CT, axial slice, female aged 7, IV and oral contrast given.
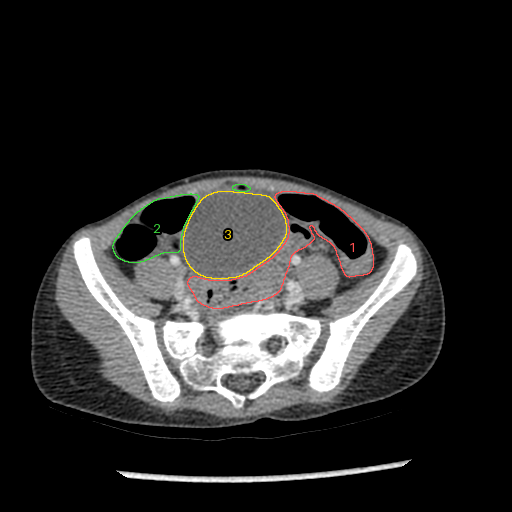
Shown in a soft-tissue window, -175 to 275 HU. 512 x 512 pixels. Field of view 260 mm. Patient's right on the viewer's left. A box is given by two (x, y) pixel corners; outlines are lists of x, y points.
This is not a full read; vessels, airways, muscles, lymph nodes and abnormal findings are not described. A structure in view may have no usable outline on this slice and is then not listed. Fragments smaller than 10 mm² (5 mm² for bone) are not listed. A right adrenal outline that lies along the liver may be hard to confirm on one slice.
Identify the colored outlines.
1: large intestine
2: small intestine
3: urinary bladder
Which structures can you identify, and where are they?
Small intestine: outline (190, 193) (197, 194) (199, 197) (183, 227) (178, 252) (164, 252) (140, 262) (124, 261) (115, 255) (112, 248) (113, 242) (137, 211) (158, 198); (232, 184)-(250, 191)
Urinary bladder: outline (217, 191) (269, 196) (285, 218) (286, 234) (277, 249) (236, 277) (200, 275) (189, 266) (183, 252) (184, 231) (192, 212) (203, 197)
Large intestine: outline (281, 191) (316, 194) (350, 216) (371, 243) (371, 271) (346, 276) (334, 247) (311, 225) (314, 239) (291, 256) (276, 294) (223, 308) (212, 308) (198, 302) (187, 284) (190, 277) (230, 280) (245, 276) (271, 258) (285, 242) (289, 232) (288, 220) (274, 197)
Bones: outline (84, 237) (89, 239) (96, 265) (116, 297) (134, 315) (154, 323) (156, 342) (163, 361) (179, 385) (179, 394) (172, 401) (164, 402) (154, 397) (129, 338) (118, 321) (87, 288) (74, 256) (74, 244); outline (254, 313) (285, 313) (319, 322) (319, 335) (303, 357) (298, 373) (272, 384) (254, 398) (249, 396) (266, 380) (262, 370) (224, 373) (219, 379) (220, 384) (244, 397) (238, 407) (214, 389) (191, 385) (180, 370) (183, 361) (172, 356) (164, 343) (163, 327) (166, 322) (196, 321) (201, 324) (203, 330) (195, 341) (195, 353) (209, 358) (227, 345) (220, 334) (219, 323) (234, 316) with a hole (272, 334) (285, 336) (289, 342) (275, 356) (259, 348) (259, 343); outline (400, 244) (411, 250) (416, 261) (415, 274) (369, 317) (359, 331) (348, 352) (336, 385) (327, 391) (314, 389) (310, 385) (309, 378) (312, 368) (325, 349) (330, 335) (330, 323) (353, 313) (365, 303) (388, 272)
Skin surface: outline (215, 170) (269, 170) (287, 174) (387, 214) (413, 231) (435, 264) (444, 300) (441, 348) (425, 375) (395, 395) (323, 417) (304, 421) (263, 420) (217, 429) (131, 425) (77, 411) (49, 399) (38, 387) (32, 372) (31, 326) (38, 288) (59, 248) (80, 228) (174, 182)